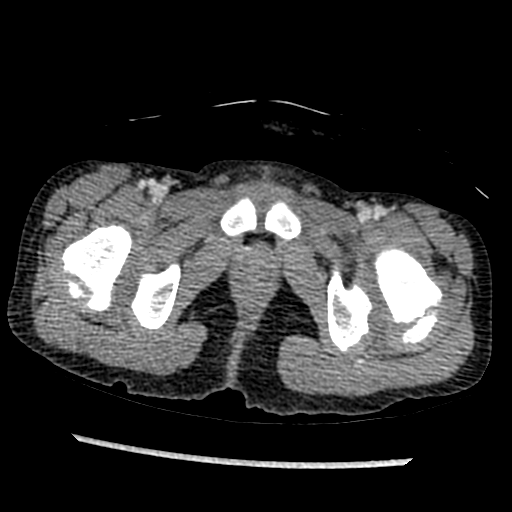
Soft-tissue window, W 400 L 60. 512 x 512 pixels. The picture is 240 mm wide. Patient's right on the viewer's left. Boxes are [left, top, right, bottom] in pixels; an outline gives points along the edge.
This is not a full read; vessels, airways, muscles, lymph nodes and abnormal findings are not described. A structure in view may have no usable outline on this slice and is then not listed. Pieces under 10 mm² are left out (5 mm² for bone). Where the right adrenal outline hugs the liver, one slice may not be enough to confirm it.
Transverse CT slice, 5-year-old male.
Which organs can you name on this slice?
Right proximal femur and left proximal femur.
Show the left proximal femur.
Outline 384,249 400,250 410,255 423,268 440,293 436,302 425,310 433,312 433,325 427,334 415,343 406,343 400,338 410,331 426,313 406,322 397,321 394,318 378,283 374,264 377,252.
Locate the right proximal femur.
Outline 110,226 118,226 126,232 130,248 111,281 109,305 104,310 97,310 88,307 88,303 94,295 93,289 78,275 66,269 63,255 68,247 82,241 95,230; [68, 281, 82, 298].
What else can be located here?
- Other bones: outline 172,264 176,264 180,271 172,309 166,320 159,327 154,329 144,327 138,321 131,307 142,275 159,274; outline 246,198 251,202 255,209 256,225 253,229 248,229 235,235 229,235 222,229 221,220 224,214 229,209 242,199; outline 279,202 282,202 298,219 300,223 300,231 295,237 286,239 275,232 266,229 265,227 267,213 273,205; outline 335,271 338,273 342,285 346,290 350,290 356,285 367,296 371,304 371,308 367,314 367,332 345,351 342,351 332,341 328,329 327,288
- Skin surface: outline 87,160 141,162 181,169 198,168 221,160 277,161 313,172 345,188 407,194 461,216 479,234 491,270 491,348 481,374 459,392 405,401 374,413 278,416 255,409 228,392 194,400 157,399 89,381 50,363 30,350 14,332 8,316 8,298 22,229 34,198 56,172